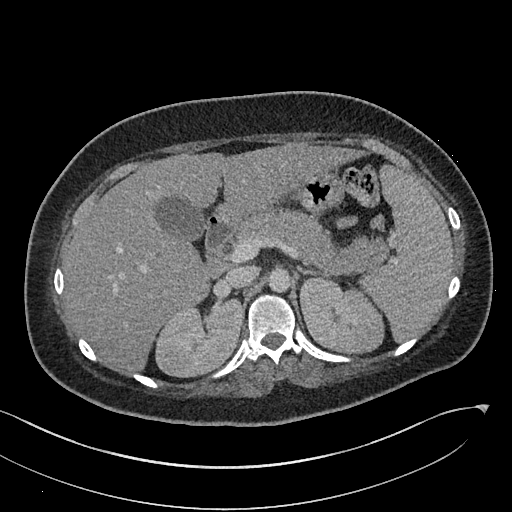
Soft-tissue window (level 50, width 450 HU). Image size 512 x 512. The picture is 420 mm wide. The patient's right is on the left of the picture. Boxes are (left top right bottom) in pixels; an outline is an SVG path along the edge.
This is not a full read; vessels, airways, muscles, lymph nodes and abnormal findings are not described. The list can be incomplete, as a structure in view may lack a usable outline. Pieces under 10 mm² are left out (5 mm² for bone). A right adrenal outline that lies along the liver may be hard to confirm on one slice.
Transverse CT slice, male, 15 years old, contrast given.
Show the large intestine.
Outline M368 163L372 165L377 173L380 186V201L377 206L373 208H368L360 204L346 189L342 179V174L344 170L349 166H353L362 170Z; outline M379 212L383 215L384 218V228L382 231H372L369 227L370 219Z.
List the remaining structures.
Liver: outline M282 145L331 146L367 153L307 177L275 204L245 217L226 204L222 184L215 201L206 207H199L180 193L159 195L151 210L153 222L166 234L197 249L210 289L201 301L180 309L164 323L155 335L141 371L124 369L100 357L72 325L64 283L66 250L93 206L124 178L152 160L198 153L233 155Z
Gallbladder: outline M164 194H178L187 198L201 213L204 220V229L197 239L192 241L175 237L163 230L155 222L153 217V207L157 199Z
Right kidney: outline M231 299L242 304L243 315L237 342L227 359L216 368L200 375L173 376L164 373L156 363L155 353L158 336L166 323L189 307L196 308L203 320L218 304Z
Duodenum: outline M212 212L222 222L233 225L235 227V231L222 249V254L230 265L229 268L222 275L216 278H211L207 274L205 268L206 223L209 215Z
Stomach: outline M222 202L240 217L241 220L238 224L236 225L222 220L215 212L214 209L216 206Z; outline M332 169H335L339 175L344 189V197L328 212L322 215H314L299 201L288 195L299 184L308 178Z
Pancreas: outline M273 208H294L306 212L328 230L338 248L347 247L361 235L381 238L388 247L387 255L378 267H369L352 274L331 275L305 263L293 247L281 241L269 238L237 239L236 228L246 217Z
Spinal canal: outline M272 333H278L284 336L282 343L275 349L269 348L261 344L260 342L265 336Z
Left kidney: outline M312 277L335 282L343 292L349 289L357 290L373 304L384 324V337L377 348L366 353H345L326 348L313 339L300 306V289L303 283Z
Left adrenal gland: (301 270 323 275)
Small intestine: outline M340 215H356L359 218L356 224L346 229L339 230L335 226V219L337 216Z
Spleen: outline M383 164L400 168L430 192L446 219L453 253V272L443 307L422 333L402 343L395 341L386 316L359 284L368 270L379 269L394 255L398 244L392 207L384 196L379 177Z
Bones: outline M57 270L60 271L63 278V287L60 293L56 290L54 285V277Z; outline M81 339L91 348L95 356V359L87 357L82 352L79 346V342Z; outline M135 374L149 378L154 382L156 386L152 387L142 383L134 377Z; outline M266 296L280 298L290 308L294 318L292 340L297 346L299 343L296 332L299 331L316 348L348 360L329 361L315 357L303 347L297 352L291 347L282 351L277 363L266 353L259 354L255 359L246 356L232 370L215 376L231 361L242 342L249 339L250 308L256 300Z with a hole M268 329L278 331L286 337L276 350H271L260 343Z; outline M413 339L415 341L408 349L397 355L395 354L396 350L402 344Z; outline M450 208L457 214L459 219V227L457 228H455L450 221V217L448 214Z; outline M455 277L459 281V287L455 294L450 297L448 293L449 286L451 281Z
Skin surface: outline M294 90L342 94L388 110L433 140L458 167L483 212L493 259L489 312L473 348L450 367L358 405L298 421L255 427L187 425L125 415L96 405L57 383L38 362L30 342L24 308V275L28 242L38 209L71 159L105 129L147 110L190 100Z